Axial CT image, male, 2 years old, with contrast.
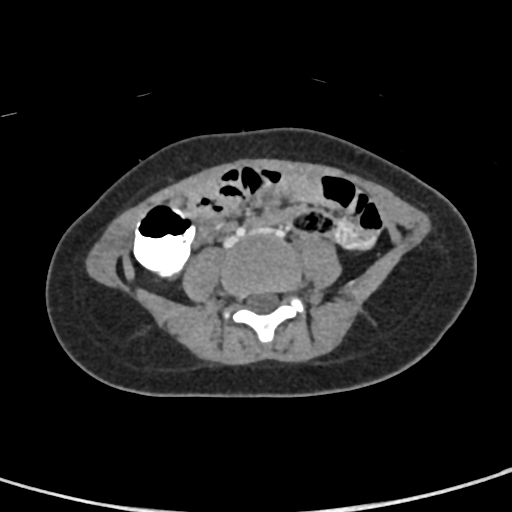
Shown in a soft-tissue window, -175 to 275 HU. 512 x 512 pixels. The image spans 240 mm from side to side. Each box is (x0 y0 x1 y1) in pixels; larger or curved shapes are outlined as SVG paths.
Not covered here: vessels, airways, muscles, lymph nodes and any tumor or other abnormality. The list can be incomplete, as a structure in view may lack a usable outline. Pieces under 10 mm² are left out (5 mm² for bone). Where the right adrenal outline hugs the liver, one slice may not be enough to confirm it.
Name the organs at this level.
Large bowel and small bowel.
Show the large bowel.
Outline M158 202L174 206L195 225V233L190 242L191 254L183 272L176 278L164 277L148 270L137 261L133 252L134 228L141 216Z; outline M325 174L338 175L351 180L377 205L383 226L370 249H348L323 235L299 233L290 225V220L296 214L310 208L320 209L338 218L343 215L342 208L324 198L322 194L321 177Z; area 17.0 cm².
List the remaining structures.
- Small bowel: outline M244 163L292 168L314 174L319 177L321 196L338 206L340 211L309 205L286 223L241 225L222 241L193 249L196 224L167 199L200 180Z; area 17.5 cm²
- Bone: outline M293 299H297L301 303L303 309L301 311H297L294 316L288 317L281 321L273 330V337L269 341H262L259 338L257 332L249 324L244 322H237L233 319V315L243 309L253 312L257 315H268L283 305L289 306Z
- Body surface (skin): outline M262 128H305L360 146L416 176L457 209L471 233L477 269L471 294L455 322L426 355L400 373L364 387L323 395L156 397L118 389L87 373L60 344L46 307L48 269L64 233L123 174L157 150L194 136Z